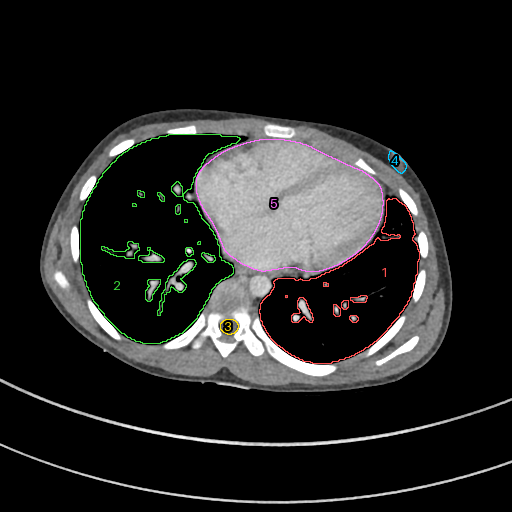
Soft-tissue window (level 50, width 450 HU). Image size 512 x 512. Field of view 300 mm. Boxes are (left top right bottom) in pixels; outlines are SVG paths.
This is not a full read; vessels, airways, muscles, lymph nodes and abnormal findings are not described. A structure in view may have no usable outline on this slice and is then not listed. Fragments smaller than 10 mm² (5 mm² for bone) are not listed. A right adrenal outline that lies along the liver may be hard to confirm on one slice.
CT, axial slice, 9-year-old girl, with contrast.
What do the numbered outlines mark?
1: left lung
2: right lung
3: spinal canal
4: left nipple region
5: heart
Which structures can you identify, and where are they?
[{"structure": "spinal canal", "location": ["(220 319 238 334)"]},
{"structure": "right lung", "location": ["outline M168 134H220L240 138L236 143L209 153L197 170L191 188L183 194L185 200L195 204L213 231L219 255L232 265L233 273L215 285L197 318L182 333L160 343H142L121 333L93 301L80 262V219L98 179L119 155L141 142Z with a hole M177 181L182 187L181 196L171 190Z with a hole M129 241L137 243L139 248L133 258L117 256L101 248L125 251L129 248Z with a hole M150 250L164 260L143 262L138 259L140 255H148Z with a hole M203 252L215 259L208 262L201 255Z with a hole M188 259L196 263L180 279L185 288L179 292L171 286L164 295L158 315L168 277Z with a hole M149 279H159L160 283L148 301L145 291Z"]},
{"structure": "left lung", "location": ["outline M388 198H396L409 211L415 233L412 239L419 251L417 274L407 304L376 341L354 355L331 363H312L291 355L270 338L260 320V303L273 288V281L277 278H315L341 266L377 237L381 240L398 238V234L381 232Z with a hole M361 295L367 297L364 302L350 299Z with a hole M300 297L306 301L312 314L311 322L304 316L297 322L291 320L294 313L300 312L297 307Z"]},
{"structure": "heart", "location": ["outline M259 139H284L306 144L362 170L379 184L383 200L381 217L374 233L360 250L341 263L319 271L295 267L261 271L240 263L224 250L198 199L196 177L202 167L221 152Z"]},
{"structure": "esophagus", "location": ["(235 264 253 274)"]},
{"structure": "left nipple region", "location": ["(388 150 406 173)"]},
{"structure": "bones", "location": ["(55 272 67 287)", "(70 227 78 260)", "(80 176 95 199)", "outline M88 301H90L95 306L101 315L113 327L119 336L118 339L111 336L96 321L90 311Z", "(110 140 133 155)", "outline M202 314L204 317V325L188 343L177 348L165 347L166 344L186 332Z", "(168 126 195 133)", "outline M242 309L249 317V329L261 343L263 352L260 355H254L248 349L244 341L241 339L235 344L234 348L224 357L220 353L212 338L209 335H202L208 326V317L210 314H218L221 316L217 326L221 334L216 339L224 343H234L236 341L234 334L240 326L239 322L233 314L235 312H240Z", "outline M256 319L258 320L262 330L267 337L277 347L288 355L308 364L331 365L335 367L334 370L325 375L316 376L298 371L282 363L268 351L266 343L252 327Z", "(265 125 296 137)", "(356 159 374 173)", "outline M401 317H403L404 320L397 332L380 348L369 355L368 352L370 348Z", "outline M414 336H417L418 340L409 351L400 353L380 365L376 363L378 360L388 356Z", "(399 189 417 214)", "(413 270 425 300)", "(417 232 428 257)"]},
{"structure": "skin surface", "location": ["outline M187 108L338 126L379 142L409 165L423 185L437 216L451 276L449 322L439 347L428 361L406 376L376 387L337 392L274 393L260 391L247 384H230L222 380L204 383L181 381L141 371L94 344L68 322L48 295L40 271L46 228L63 191L91 151L115 128L143 114Z"]}]